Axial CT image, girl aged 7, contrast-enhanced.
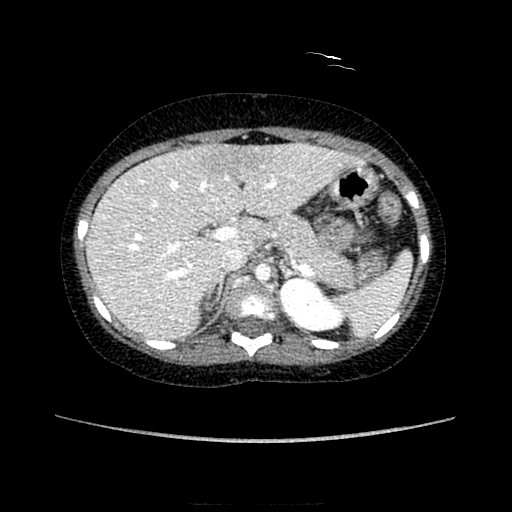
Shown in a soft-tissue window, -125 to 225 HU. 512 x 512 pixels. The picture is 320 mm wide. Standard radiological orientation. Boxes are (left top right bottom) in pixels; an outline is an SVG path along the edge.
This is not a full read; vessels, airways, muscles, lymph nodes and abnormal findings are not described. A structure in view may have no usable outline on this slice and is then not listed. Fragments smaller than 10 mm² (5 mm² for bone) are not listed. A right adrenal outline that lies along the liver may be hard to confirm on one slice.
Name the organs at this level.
Spinal canal, liver, spleen, stomach, pancreas, small intestine, large intestine, right adrenal gland, left adrenal gland and left kidney.
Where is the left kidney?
Outline M293 278L308 280L315 284L338 308L342 315L341 321L332 328L315 331L303 329L294 324L285 314L280 302V290L283 284Z; 9.1 cm².
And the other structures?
- Spinal canal: outline M245 318H254L263 322L264 330L258 335L251 336L244 334L239 329L237 322Z
- Liver: outline M290 143L319 146L365 163L347 167L298 206L268 218L261 240L256 245L228 248L201 296L199 323L194 331L180 337L160 338L128 328L99 291L86 260L88 230L96 207L109 187L139 164L176 150L210 144L270 146Z; 114.0 cm²
- Spleen: outline M403 250L410 252L412 263L407 285L400 302L374 331L363 337L355 335L336 301L337 297L364 288L374 282L391 266L397 255Z; 12.3 cm²
- Stomach: outline M363 166H369L372 168L378 178L377 194L369 203L361 207L349 208L340 205L326 195V189L330 182L339 174L346 170Z; 6.6 cm²
- Pancreas: outline M286 214H295L304 219L321 246L333 250L346 260L351 269L352 285L339 287L320 280L309 265L299 262L294 257L287 241L281 235L266 230L267 223L270 220Z; 10.7 cm²
- Small intestine: outline M323 213H331L336 216L344 217L358 228L372 231L373 237L365 243L351 244L341 251L325 246L321 243L314 225V218L317 215Z; 5.8 cm²
- Large intestine: outline M377 246H379L382 250L385 261V267L370 282L364 285H360L358 283L356 273V265L358 259L368 249Z; outline M383 190H389L395 193L401 202V214L398 223L394 227L386 226L378 213V196Z; 6.2 cm²
- Right adrenal gland: outline M222 271H225V275L223 278L222 289L219 299L211 309L206 310L205 304L209 289Z; 1.7 cm²
- Left adrenal gland: (278 261 297 278)
- Bones: (78 220 87 238); (94 297 110 320); (147 340 174 349); outline M235 332L251 340L265 334H269L271 341L268 344L260 346L253 354L250 355L243 346L238 345L232 341V334Z; outline M252 296L257 299L260 303L268 307L266 313L265 312L263 315H259L256 313H243L244 307L242 304H244Z; (312 339 337 349); (374 313 398 337); (406 192 418 207); (420 235 429 261)
- Skin surface: outline M220 92L301 96L353 110L388 132L425 178L437 202L445 234L443 284L424 333L391 368L368 378L343 383L252 381L225 388L194 389L162 385L137 377L106 360L85 338L70 308L60 265L62 224L74 189L105 147L144 114L177 100Z